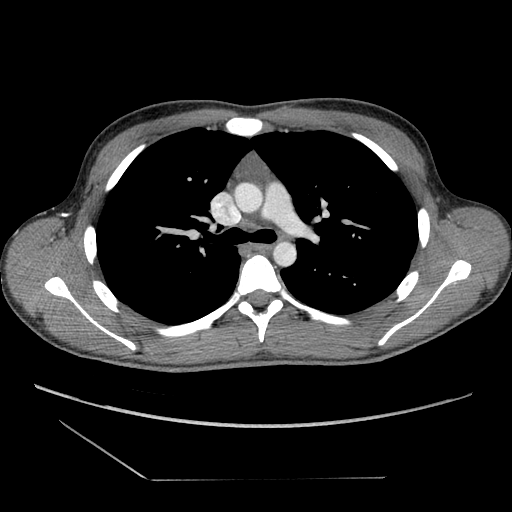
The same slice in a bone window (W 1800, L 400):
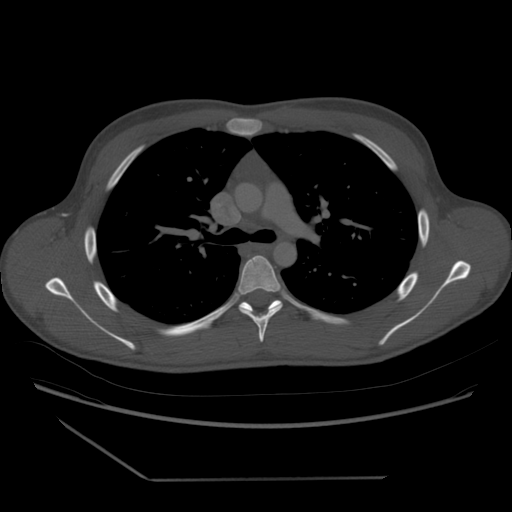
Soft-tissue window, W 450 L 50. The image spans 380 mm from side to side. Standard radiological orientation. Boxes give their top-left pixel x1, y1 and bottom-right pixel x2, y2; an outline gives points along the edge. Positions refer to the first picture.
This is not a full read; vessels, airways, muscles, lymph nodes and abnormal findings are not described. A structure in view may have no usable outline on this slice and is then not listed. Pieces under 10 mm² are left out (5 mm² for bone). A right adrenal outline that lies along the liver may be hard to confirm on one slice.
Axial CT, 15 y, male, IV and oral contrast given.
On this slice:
- Right lung: outline [192, 128, 253, 139, 253, 147, 235, 164, 223, 188, 210, 199, 207, 214, 189, 215, 206, 232, 218, 235, 238, 228, 252, 238, 234, 244, 239, 255, 237, 280, 230, 295, 218, 307, 191, 321, 164, 323, 133, 309, 113, 293, 98, 258, 96, 230, 110, 193, 128, 167, 153, 144] with a hole [156, 224, 183, 229, 194, 227, 202, 232, 204, 238, 189, 240, 186, 236, 165, 234, 154, 241, 158, 233, 154, 227] with a hole [200, 244, 206, 249, 204, 258, 197, 250]
- Thymus: x1=233 y1=151 x2=269 y2=176
- Spinal canal: x1=249 y1=289 x2=268 y2=307
- Esophagus: x1=252 y1=244 x2=270 y2=253
- Left lung: outline [318, 130, 339, 134, 368, 148, 404, 186, 417, 217, 417, 243, 402, 279, 383, 298, 350, 313, 332, 313, 301, 301, 291, 293, 281, 275, 298, 258, 298, 239, 317, 246, 320, 244, 315, 226, 328, 218, 330, 211, 328, 202, 321, 195, 319, 212, 307, 222, 302, 219, 288, 188, 264, 160, 264, 136, 272, 132, 287, 134] with a hole [342, 217, 368, 225, 371, 229, 346, 226, 339, 221]
- Bones: outline [53, 277, 59, 277, 64, 282, 68, 291, 75, 301, 93, 320, 108, 331, 124, 339, 129, 340, 133, 343, 135, 348, 129, 348, 122, 342, 100, 329, 91, 322, 72, 301, 66, 297, 57, 296, 48, 291, 44, 285, 49, 279]; x1=84 y1=227 x2=95 y2=262; outline [95, 281, 101, 282, 111, 292, 116, 300, 115, 306, 117, 311, 111, 310, 100, 299, 93, 287, 93, 283]; outline [141, 145, 143, 146, 143, 148, 129, 163, 115, 184, 109, 189, 107, 189, 106, 186, 108, 180, 115, 169, 129, 153]; outline [255, 255, 263, 256, 272, 266, 280, 285, 279, 290, 266, 291, 258, 288, 245, 294, 241, 294, 232, 305, 214, 319, 206, 328, 197, 329, 191, 333, 178, 336, 169, 336, 161, 331, 198, 320, 225, 305, 235, 293, 239, 292, 238, 286, 240, 284, 242, 269, 245, 263]; x1=226 y1=118 x2=261 y2=135; outline [275, 299, 280, 300, 282, 306, 269, 318, 263, 340, 260, 341, 257, 334, 257, 325, 248, 315, 242, 313, 239, 310, 238, 306, 241, 302, 245, 301, 252, 307, 252, 313, 254, 315, 260, 315, 264, 314, 267, 311, 268, 306]; outline [282, 291, 304, 306, 329, 316, 342, 318, 345, 322, 331, 323, 319, 318, 317, 319, 306, 309, 298, 307, 284, 298, 281, 293]; outline [355, 133, 367, 138, 378, 145, 394, 161, 397, 166, 396, 169, 391, 169, 372, 149, 356, 138, 353, 135]; outline [458, 260, 463, 260, 471, 266, 470, 272, 467, 277, 460, 280, 456, 280, 455, 282, 451, 282, 442, 288, 434, 300, 418, 316, 405, 325, 398, 328, 383, 344, 380, 345, 378, 342, 391, 328, 396, 324, 414, 315, 429, 301, 447, 277, 453, 264]; outline [412, 272, 417, 273, 417, 281, 412, 290, 402, 300, 398, 300, 399, 295, 397, 289, 405, 277]; x1=418 y1=210 x2=429 y2=246
- Skin surface: outline [304, 98, 360, 100, 398, 114, 423, 136, 437, 172, 450, 191, 492, 208, 506, 220, 511, 239, 510, 279, 491, 304, 438, 337, 380, 361, 355, 365, 264, 365, 182, 373, 125, 367, 72, 355, 38, 336, 11, 308, 1, 291, 1, 248, 25, 221, 56, 205, 69, 193, 88, 148, 115, 120, 145, 106, 174, 100, 216, 100, 255, 105]